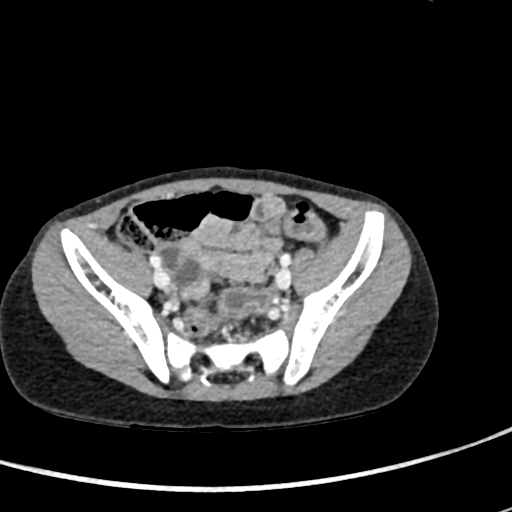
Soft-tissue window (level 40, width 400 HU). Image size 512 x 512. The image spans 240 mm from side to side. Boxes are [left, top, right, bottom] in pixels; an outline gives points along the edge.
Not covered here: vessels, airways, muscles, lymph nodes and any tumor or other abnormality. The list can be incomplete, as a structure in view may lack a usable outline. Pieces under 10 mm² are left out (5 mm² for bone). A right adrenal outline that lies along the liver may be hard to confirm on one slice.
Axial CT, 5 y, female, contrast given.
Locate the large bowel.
Outline 197,190 211,192 210,211 182,240 145,253 125,245 118,237 117,224 132,204 170,198; outline 272,284 279,288 280,294 271,299 265,313 226,321 214,333 206,336 190,337 187,334 184,320 186,309 209,295 233,287 264,288; [264, 201, 327, 243].
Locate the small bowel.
Outline 216,190 249,195 274,194 284,202 283,208 263,225 267,235 280,236 283,240 277,255 279,267 265,284 243,283 217,275 201,299 184,302 180,300 179,288 156,253 181,243 196,231 212,213.
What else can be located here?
- Bone: outline 65,229 81,241 114,281 147,303 164,343 173,334 194,347 184,365 167,365 166,380 160,379 153,372 123,326 80,282 62,244 62,232; outline 368,212 379,212 383,216 379,256 367,277 346,298 328,324 307,370 295,382 288,383 285,380 288,358 269,372 256,351 248,352 238,363 227,368 217,366 207,353 213,346 250,344 277,331 283,332 287,340 292,341 304,300 329,285 347,265 360,239
- Body surface (skin): outline 210,166 273,169 354,188 383,200 404,219 415,235 431,272 437,296 438,324 433,347 424,366 392,403 373,413 315,425 258,431 207,429 185,432 118,427 70,419 35,407 17,391 1,368 1,287 41,227 59,212 115,188 159,174